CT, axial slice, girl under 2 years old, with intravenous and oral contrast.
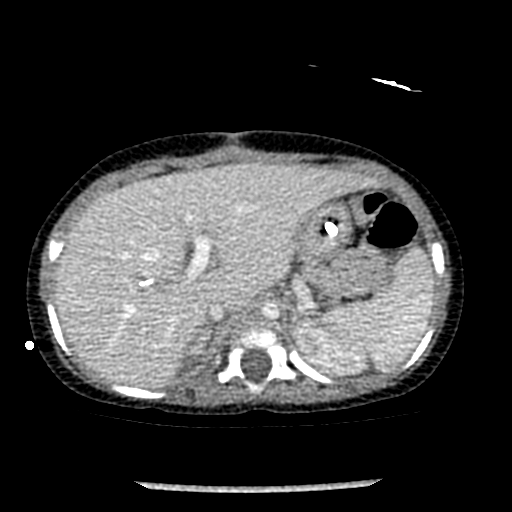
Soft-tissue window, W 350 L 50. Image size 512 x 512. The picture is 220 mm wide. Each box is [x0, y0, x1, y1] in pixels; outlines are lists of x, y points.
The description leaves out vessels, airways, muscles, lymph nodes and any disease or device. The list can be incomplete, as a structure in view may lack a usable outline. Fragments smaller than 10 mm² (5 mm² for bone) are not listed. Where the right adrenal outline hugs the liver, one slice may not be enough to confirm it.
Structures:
| Organ or tissue | Where |
|---|---|
| Spinal canal | [241, 348, 271, 383] |
| Liver | outline 234,163 345,168 381,180 385,187 338,194 308,210 297,225 295,253 286,270 237,308 210,303 198,333 182,354 177,371 169,381 153,386 130,386 107,379 86,367 73,353 62,332 55,304 57,267 66,236 74,222 97,199 120,186; 74.9 cm² |
| Spleen | outline 413,244 420,244 425,249 433,270 429,323 420,342 400,367 393,371 378,371 363,347 335,334 317,319 336,307 368,300 389,289 397,261; 13.7 cm² |
| Stomach | outline 338,196 345,199 351,213 352,240 350,244 343,250 321,261 307,262 303,260 297,251 298,228 301,220 316,206; 5.2 cm² |
| Pancreas | [298, 262, 341, 298]; 1.9 cm² |
| Small intestine | outline 392,200 403,202 414,212 421,224 422,232 403,250 395,262 386,260 376,269 369,290 364,296 348,298 344,295 340,280 328,261 353,246 381,207; 8.1 cm² |
| Large intestine | [349, 189, 390, 227]; [371, 262, 392, 295]; 2.7 cm² |
| Right adrenal gland | [186, 325, 211, 354] |
| Left adrenal gland | [289, 305, 305, 325] |
| Left kidney | outline 302,318 312,320 339,339 360,347 368,362 365,370 357,374 335,377 326,375 313,367 303,357 292,337 292,326; 5.1 cm² |
| Bones | outline 49,305 53,307 61,331 61,335 67,350 65,350 62,347 55,337 48,313; [49, 241, 62, 260]; [114, 386, 162, 398]; [218, 348, 243, 382]; outline 253,331 257,334 263,333 265,331 270,332 274,335 273,336 275,339 272,344 278,345 284,349 286,355 285,364 295,374 292,378 267,378 272,369 272,358 267,350 268,349 264,346 252,342 246,343 243,341 243,339 250,336; outline 293,351 295,351 297,355 307,365 322,376 327,378 329,381 319,381 301,371 290,359 290,354; outline 429,331 431,331 431,335 425,348 411,364 406,366 422,339; [432, 243, 443, 273] |
| Skin surface | outline 248,130 306,132 358,144 405,169 432,194 457,238 464,276 459,323 438,366 420,385 403,395 323,413 185,416 107,405 71,390 58,379 35,349 26,303 30,253 36,235 52,208 92,166 128,146 176,134 |